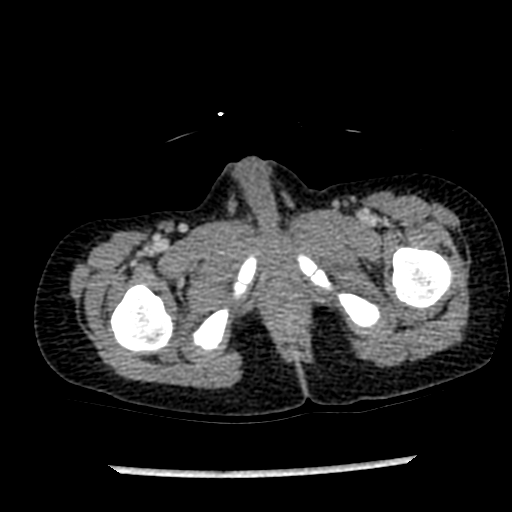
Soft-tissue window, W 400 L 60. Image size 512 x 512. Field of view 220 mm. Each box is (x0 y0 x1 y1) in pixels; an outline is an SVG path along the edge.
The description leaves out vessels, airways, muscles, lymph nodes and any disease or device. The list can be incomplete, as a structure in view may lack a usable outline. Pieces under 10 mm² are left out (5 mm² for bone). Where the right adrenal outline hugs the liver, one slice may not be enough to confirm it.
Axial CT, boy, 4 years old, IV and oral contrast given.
Structures:
| Structure | Location |
|---|---|
| Prostate | outline M281 269H286L297 280L299 286L298 294L294 298L287 301H274L265 298L262 292V283L265 276L274 270Z; 1.8 cm² |
| Right proximal femur | outline M138 284L157 293L173 323V332L169 343L158 352L127 350L118 343L110 328L109 320L112 312L128 289Z; 6.1 cm² |
| Left proximal femur | outline M401 246L433 251L442 256L449 266L451 278L447 288L439 299L426 307L411 306L396 297L392 286V253Z; 5.5 cm² |
| Other bones | outline M223 309L227 311L228 315L223 335L217 347L211 349H204L200 345H197L194 342V333L212 314Z; (234 257 256 296); (298 255 329 288); outline M343 293L353 294L373 304L377 308L379 313V317L377 320L370 326H361L355 323L340 302L339 295Z |
| Skin surface | outline M250 157L280 164L317 186L395 174L425 173L449 180L472 194L491 215L510 256V303L484 363L457 379L399 397L342 406L309 405L253 417L205 416L143 407L84 389L61 377L44 358L34 330L38 284L50 255L60 241L74 229L95 220L189 207L208 191L228 166Z |